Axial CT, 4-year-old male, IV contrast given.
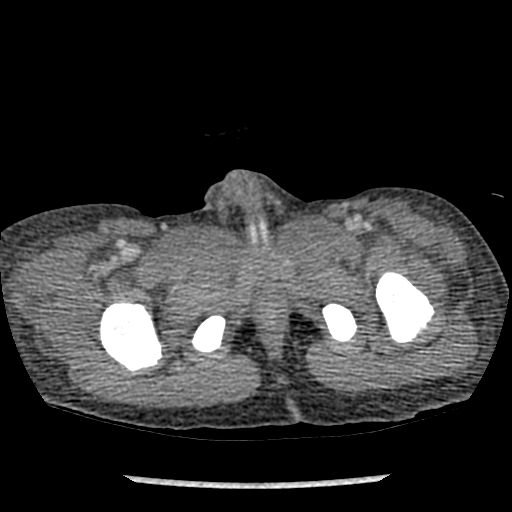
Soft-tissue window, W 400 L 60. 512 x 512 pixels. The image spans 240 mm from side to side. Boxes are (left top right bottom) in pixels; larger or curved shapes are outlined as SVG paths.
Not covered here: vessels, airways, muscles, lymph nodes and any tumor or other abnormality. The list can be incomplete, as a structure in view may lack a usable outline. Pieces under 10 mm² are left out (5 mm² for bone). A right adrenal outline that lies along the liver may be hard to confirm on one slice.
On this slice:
The right proximal femur is at outline M114 301L144 304L149 310L162 346V358L154 366L140 371H130L111 358L104 350L99 334L100 313L107 304Z. Left proximal femur at outline M385 270L400 272L409 277L421 289L435 309L436 316L431 325L420 336L407 344H399L392 340L374 297L376 284Z. Other bones: (192 315 225 352); (322 303 356 341). Skin surface: outline M241 169L262 174L290 192L309 199L339 198L378 187H406L435 194L460 210L487 243L510 286V300L495 344L472 390L453 404L398 423L331 427L294 425L247 430L134 429L83 417L51 404L36 386L22 359L1 303V229L39 212L89 203L121 204L158 215L184 212L196 206L221 178Z.